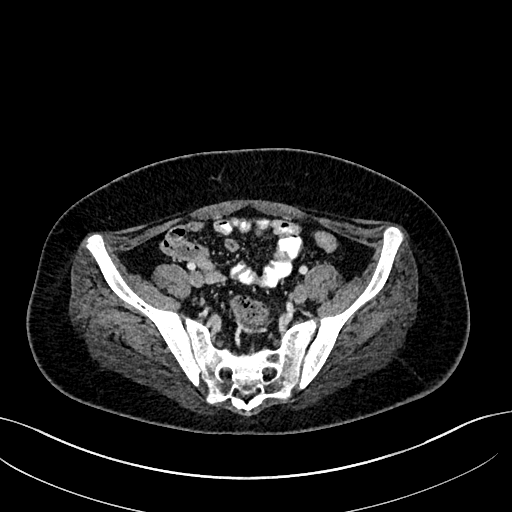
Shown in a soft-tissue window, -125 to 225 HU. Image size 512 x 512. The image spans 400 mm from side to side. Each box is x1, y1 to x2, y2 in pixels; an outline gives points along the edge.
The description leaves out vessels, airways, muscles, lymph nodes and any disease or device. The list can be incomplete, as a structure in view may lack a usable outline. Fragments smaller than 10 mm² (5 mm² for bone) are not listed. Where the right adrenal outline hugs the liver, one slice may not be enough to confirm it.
CT, axial slice, male aged 16, contrast given.
On this slice:
Small intestine: outline [191, 221, 202, 221, 205, 223, 199, 231, 187, 232, 185, 234, 186, 240, 191, 243, 203, 245, 208, 249, 209, 258, 215, 265, 215, 268, 226, 277, 225, 280, 207, 284, 200, 268, 195, 262, 187, 259, 179, 259, 172, 255, 168, 255, 161, 250, 159, 244, 171, 228]; outline [233, 217, 279, 219, 301, 226, 299, 234, 302, 240, 301, 251, 291, 260, 292, 269, 290, 273, 279, 278, 275, 287, 260, 287, 254, 283, 245, 284, 229, 277, 230, 268, 241, 260, 261, 276, 262, 270, 272, 257, 278, 241, 278, 236, 272, 233, 271, 227, 259, 238, 252, 231, 240, 232, 236, 226, 233, 226, 227, 235, 223, 235, 212, 227, 212, 222, 216, 220]; x1=224 y1=238 x2=239 y2=251. Large intestine at x1=230 y1=294 x2=269 y2=326; x1=314 y1=230 x2=337 y2=253. Bones: outline [94, 235, 101, 237, 121, 278, 139, 298, 154, 308, 177, 314, 194, 360, 187, 319, 207, 329, 216, 350, 226, 350, 236, 357, 251, 356, 264, 349, 275, 351, 290, 328, 313, 321, 315, 327, 303, 350, 289, 395, 266, 397, 249, 410, 236, 407, 230, 397, 210, 402, 208, 384, 201, 374, 198, 374, 195, 385, 154, 322, 110, 287, 87, 247, 88, 239] with a hole [268, 365, 278, 370, 272, 382, 261, 378, 261, 369] with a hole [222, 366, 230, 367, 233, 372, 232, 377, 223, 383, 217, 374] with a hole [233, 383, 246, 391, 254, 392, 260, 387, 262, 392, 245, 404, 228, 393]; outline [389, 228, 396, 228, 401, 235, 401, 240, 393, 257, 387, 278, 379, 291, 356, 309, 344, 322, 322, 366, 312, 379, 301, 388, 300, 381, 305, 358, 318, 335, 322, 318, 335, 316, 345, 311, 366, 289, 382, 252, 384, 234]. Skin surface: outline [249, 148, 294, 148, 342, 158, 398, 182, 431, 207, 445, 225, 457, 250, 469, 305, 469, 334, 453, 372, 436, 389, 414, 401, 345, 425, 293, 435, 208, 435, 169, 429, 92, 407, 57, 389, 36, 364, 28, 341, 26, 314, 42, 249, 58, 219, 91, 192, 149, 164, 198, 152].